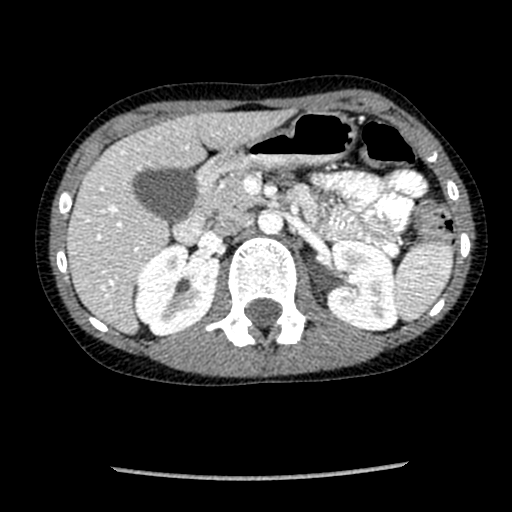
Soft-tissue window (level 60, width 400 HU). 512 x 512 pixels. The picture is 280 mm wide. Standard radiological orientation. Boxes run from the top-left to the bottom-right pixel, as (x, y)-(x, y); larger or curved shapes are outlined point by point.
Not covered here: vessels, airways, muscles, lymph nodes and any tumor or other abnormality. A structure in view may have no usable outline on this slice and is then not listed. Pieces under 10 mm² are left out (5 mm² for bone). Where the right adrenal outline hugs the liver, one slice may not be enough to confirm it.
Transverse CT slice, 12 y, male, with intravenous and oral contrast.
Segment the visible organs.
- Vertebral canal: (246, 299)-(279, 325)
- Liver: outline (277, 109) (296, 110) (277, 125) (239, 145) (216, 149) (203, 143) (207, 156) (193, 165) (155, 164) (131, 174) (129, 193) (132, 200) (142, 211) (167, 224) (169, 237) (136, 274) (131, 291) (131, 305) (137, 321) (133, 335) (111, 327) (92, 313) (74, 285) (66, 236) (82, 182) (101, 154) (130, 134) (181, 116)
- Gallbladder: outline (166, 166) (183, 168) (189, 171) (195, 179) (196, 196) (193, 206) (189, 214) (176, 223) (164, 221) (143, 209) (135, 200) (131, 188) (132, 180) (139, 171)
- Spleen: outline (435, 241) (447, 242) (451, 247) (452, 262) (449, 276) (441, 292) (423, 313) (408, 321) (404, 320) (400, 317) (396, 304) (396, 274) (412, 249)
- Stomach: outline (313, 111) (337, 114) (352, 125) (355, 132) (354, 142) (343, 156) (324, 163) (294, 163) (280, 167) (259, 165) (249, 157) (247, 150) (252, 142) (285, 131) (300, 115)
- Pancreas: outline (241, 171) (248, 171) (249, 173) (242, 182) (245, 192) (251, 196) (258, 196) (260, 198) (259, 201) (239, 213) (215, 220) (208, 219) (204, 212) (204, 208) (211, 191) (226, 176)
- Duodenum: outline (234, 149) (241, 149) (244, 152) (249, 161) (249, 166) (230, 169) (222, 173) (215, 180) (203, 202) (202, 213) (204, 223) (199, 237) (191, 245) (185, 245) (179, 242) (174, 237) (172, 229) (184, 221) (195, 208) (198, 198) (197, 173) (199, 169) (216, 155)
- Small bowel: outline (349, 169) (379, 177) (395, 170) (411, 170) (421, 174) (426, 181) (428, 190) (414, 198) (413, 213) (397, 240) (399, 252) (395, 257) (368, 241) (321, 238) (308, 225) (300, 206) (286, 201) (286, 191) (305, 182) (315, 201) (324, 209) (333, 207) (338, 196) (316, 187) (309, 173)
- Large bowel: (357, 120)-(416, 166); (413, 200)-(457, 243)
- Right kidney: outline (173, 245) (182, 245) (187, 249) (181, 278) (190, 278) (205, 262) (218, 259) (215, 290) (208, 310) (200, 319) (179, 331) (156, 335) (136, 312) (137, 281) (142, 268) (160, 251)
- Left kidney: outline (340, 240) (352, 240) (374, 246) (389, 260) (396, 308) (396, 320) (389, 328) (373, 330) (357, 327) (342, 320) (330, 309) (328, 294) (336, 288) (344, 288) (350, 284) (347, 275) (334, 265) (332, 259) (332, 248)
- Bone: (57, 251)-(66, 272); (59, 193)-(71, 213); (89, 317)-(107, 331); outline (258, 237) (279, 242) (293, 260) (296, 275) (293, 301) (296, 309) (305, 317) (300, 338) (293, 344) (277, 341) (282, 330) (277, 323) (282, 307) (270, 297) (254, 298) (243, 309) (251, 322) (247, 332) (254, 340) (252, 344) (238, 346) (228, 339) (222, 328) (206, 329) (206, 326) (218, 322) (230, 312) (232, 295) (228, 283) (234, 271) (236, 251) (246, 241); (430, 299)-(443, 315); (447, 181)-(458, 200); (460, 233)-(470, 256)
- Body surface (skin): outline (324, 74) (369, 78) (402, 94) (448, 141) (475, 181) (487, 228) (485, 262) (469, 301) (450, 329) (427, 352) (401, 367) (330, 381) (215, 387) (179, 385) (131, 377) (94, 360) (75, 341) (53, 310) (36, 266) (35, 228) (40, 199) (50, 173) (72, 140) (114, 102) (156, 86) (182, 82) (268, 83)